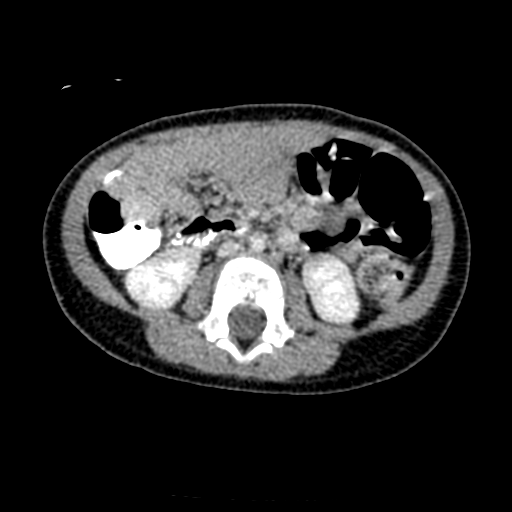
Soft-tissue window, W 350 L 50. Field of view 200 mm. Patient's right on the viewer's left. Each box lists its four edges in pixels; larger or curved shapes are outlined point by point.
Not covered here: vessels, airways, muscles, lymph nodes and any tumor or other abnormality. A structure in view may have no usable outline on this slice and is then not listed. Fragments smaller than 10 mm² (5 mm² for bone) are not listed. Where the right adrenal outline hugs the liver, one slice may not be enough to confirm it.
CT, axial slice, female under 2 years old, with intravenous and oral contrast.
Anatomy:
| Organ or tissue | Where |
|---|---|
| Small bowel | outline (256, 125) (305, 128) (379, 147) (364, 159) (357, 172) (353, 190) (356, 210) (328, 211) (303, 221) (294, 231) (298, 253) (286, 252) (275, 243) (275, 230) (282, 220) (280, 215) (265, 222) (253, 220) (251, 229) (245, 234) (217, 240) (208, 247) (193, 244) (166, 247) (166, 235) (171, 224) (169, 215) (165, 212) (151, 217) (132, 215) (124, 200) (111, 189) (113, 182) (123, 174) (137, 178) (146, 176) (144, 166) (134, 157) (141, 148) (207, 132); area 33.8 cm² |
| Large bowel | outline (129, 160) (138, 163) (144, 175) (123, 172) (110, 182) (110, 191) (123, 202) (130, 218) (153, 219) (165, 215) (169, 221) (159, 246) (141, 260) (122, 269) (113, 266) (104, 258) (88, 226) (86, 210) (90, 196) (102, 179); outline (380, 151) (394, 153) (412, 167) (433, 214) (431, 241) (417, 262) (404, 292) (387, 307) (378, 305) (366, 294) (346, 259) (332, 251) (307, 251) (297, 238) (298, 229) (312, 219) (331, 213) (360, 212) (355, 201) (360, 171) (366, 160); area 24.4 cm² |
| Right kidney | outline (177, 247) (194, 247) (199, 251) (200, 261) (193, 279) (176, 302) (165, 309) (149, 309) (137, 303) (126, 287) (125, 279) (129, 271) (143, 260); area 5.1 cm² |
| Left kidney | outline (317, 253) (330, 254) (339, 259) (346, 266) (355, 283) (359, 297) (359, 310) (355, 319) (348, 323) (327, 322) (318, 315) (312, 305) (310, 295) (302, 280) (302, 266) (307, 258); area 4.7 cm² |
| Bone | outline (242, 256) (258, 259) (275, 271) (282, 289) (283, 320) (293, 334) (280, 347) (271, 344) (271, 352) (261, 352) (249, 360) (240, 361) (216, 344) (219, 338) (208, 340) (205, 330) (198, 326) (211, 311) (216, 286) (224, 266) with a hole (248, 293) (255, 297) (255, 303) (265, 311) (267, 324) (262, 334) (263, 342) (242, 356) (227, 338) (227, 314) (234, 305) (242, 302) |
| Body surface (skin) | outline (247, 103) (323, 105) (379, 122) (416, 145) (449, 179) (463, 207) (469, 231) (467, 283) (446, 332) (436, 346) (411, 368) (378, 383) (329, 394) (265, 394) (206, 387) (162, 377) (120, 361) (87, 339) (61, 309) (46, 270) (42, 236) (50, 200) (68, 171) (96, 146) (138, 124) (181, 112) |